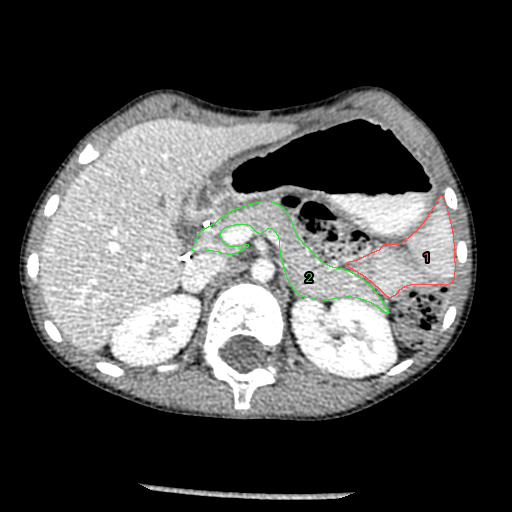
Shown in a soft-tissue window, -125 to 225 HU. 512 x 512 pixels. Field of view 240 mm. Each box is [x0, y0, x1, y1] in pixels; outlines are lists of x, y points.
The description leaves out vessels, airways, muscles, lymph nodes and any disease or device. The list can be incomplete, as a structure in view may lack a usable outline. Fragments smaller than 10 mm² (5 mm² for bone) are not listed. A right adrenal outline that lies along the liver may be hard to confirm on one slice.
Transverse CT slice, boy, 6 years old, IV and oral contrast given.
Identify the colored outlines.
1: small intestine
2: pancreas
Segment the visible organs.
- Spinal canal: [223, 335, 264, 371]
- Liver: outline 158,118 181,118 220,126 266,121 299,125 273,141 234,152 186,194 181,217 174,224 183,242 178,285 128,310 116,321 99,347 82,351 62,335 42,299 38,273 42,238 75,176 94,163 125,131 146,120; 60.2 cm²
- Stomach: outline 359,114 370,115 396,131 421,156 437,180 435,198 420,222 403,237 388,239 376,235 346,219 328,201 308,190 281,191 245,203 234,203 227,197 220,181 221,169 232,157 324,122; 35.5 cm²
- Pancreas: outline 261,201 271,201 281,206 289,215 298,237 321,261 363,279 374,289 389,312 356,297 324,300 299,295 286,277 279,239 270,228 258,233 246,224 225,227 220,236 228,246 248,244 236,253 192,250 201,230 231,210; 13.7 cm²
- Duodenum: outline 210,178 218,182 221,190 231,205 222,213 205,219 195,225 189,226 187,224 187,218 184,213 184,208 188,198 200,184; 3.1 cm²
- Small intestine: outline 440,195 445,201 453,233 455,271 451,283 411,284 388,297 364,276 345,265 378,250 384,244 403,241 420,226; 11.7 cm²
- Large intestine: outline 286,193 304,193 319,198 344,218 372,235 377,246 349,259 333,261 324,259 302,237 291,212 276,199 277,196; outline 415,287 445,289 449,291 449,295 432,336 419,349 408,350 402,347 398,339 391,301 404,290; 13.8 cm²
- Right kidney: outline 178,293 195,296 201,302 197,323 187,342 175,354 159,363 134,366 117,359 110,348 110,337 116,325 142,304; 10.4 cm²
- Left kidney: outline 300,299 328,303 352,300 377,308 391,331 395,362 382,372 361,377 339,376 319,367 303,353 292,327 292,305; 14.5 cm²
- Bones: [27, 253, 37, 278]; [44, 195, 58, 216]; [44, 320, 61, 341]; [78, 144, 98, 163]; [96, 362, 122, 376]; [160, 366, 171, 370]; outline 235,285 251,285 269,292 278,304 283,323 281,337 273,345 264,344 253,335 237,333 231,335 217,349 219,358 239,374 247,374 269,363 277,367 278,376 273,382 254,389 246,409 235,407 233,388 227,381 215,376 204,350 214,304 223,292; [388, 360, 412, 375]; [443, 306, 455, 328]; [445, 188, 457, 208]; [456, 241, 467, 262]
- Skin surface: outline 359,86 373,86 390,92 430,128 447,154 471,209 477,252 471,307 456,341 436,365 400,391 350,415 322,421 282,421 195,417 159,411 96,387 52,356 37,336 24,304 19,276 20,248 26,224 41,192 65,157 92,128 134,98 161,89 185,92 230,107 270,109 311,102